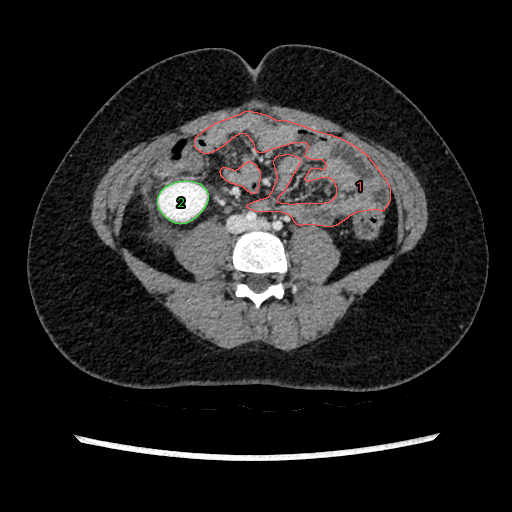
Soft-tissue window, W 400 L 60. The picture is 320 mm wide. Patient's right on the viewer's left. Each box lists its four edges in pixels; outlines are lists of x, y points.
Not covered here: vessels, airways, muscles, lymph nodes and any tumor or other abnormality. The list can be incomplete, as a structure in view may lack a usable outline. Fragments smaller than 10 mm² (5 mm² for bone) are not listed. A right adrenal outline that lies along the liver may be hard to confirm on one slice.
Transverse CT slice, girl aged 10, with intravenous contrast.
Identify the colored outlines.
1: small intestine
2: right kidney
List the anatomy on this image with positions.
| Label | Position |
|---|---|
| Small intestine | outline (244, 111) (293, 122) (354, 145) (369, 157) (386, 179) (390, 187) (389, 203) (382, 211) (357, 211) (333, 226) (299, 225) (286, 213) (255, 211) (246, 207) (271, 192) (277, 178) (273, 160) (278, 155) (290, 154) (300, 159) (285, 190) (277, 198) (278, 202) (328, 202) (335, 196) (336, 187) (328, 177) (304, 179) (311, 168) (323, 169) (326, 166) (321, 159) (305, 156) (308, 146) (305, 142) (258, 152) (248, 136) (240, 133) (209, 153) (203, 153) (194, 146) (195, 137) (203, 130); left=219, top=161, right=260, bottom=193 |
| Large intestine | left=150, top=135, right=203, bottom=180; left=352, top=211, right=386, bottom=241 |
| Right kidney | left=157, top=180, right=208, bottom=223 |
| Bones | left=232, top=231, right=287, bottom=273; outline (239, 284) (246, 285) (254, 293) (262, 293) (271, 285) (281, 284) (283, 295) (280, 298) (271, 295) (263, 300) (258, 307) (256, 307) (255, 303) (249, 297) (238, 297) (235, 294) (237, 286) |
| Skin surface | outline (288, 44) (330, 49) (379, 74) (417, 107) (455, 157) (477, 199) (488, 250) (487, 280) (470, 327) (434, 366) (403, 384) (380, 391) (268, 385) (137, 389) (108, 383) (85, 373) (71, 363) (48, 337) (34, 309) (28, 285) (26, 263) (30, 231) (42, 194) (56, 168) (93, 116) (126, 83) (150, 66) (176, 54) (202, 48) (229, 50) (255, 62) (274, 48) |